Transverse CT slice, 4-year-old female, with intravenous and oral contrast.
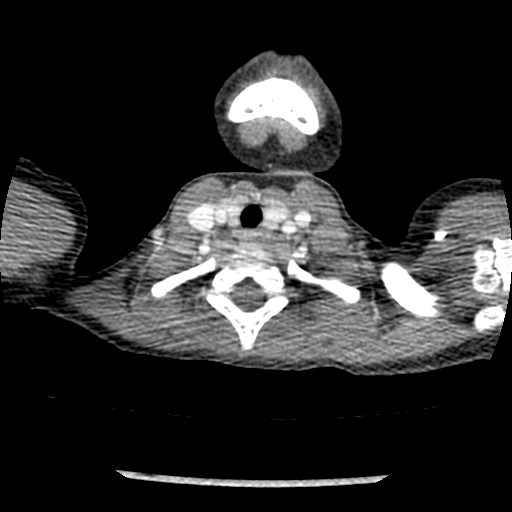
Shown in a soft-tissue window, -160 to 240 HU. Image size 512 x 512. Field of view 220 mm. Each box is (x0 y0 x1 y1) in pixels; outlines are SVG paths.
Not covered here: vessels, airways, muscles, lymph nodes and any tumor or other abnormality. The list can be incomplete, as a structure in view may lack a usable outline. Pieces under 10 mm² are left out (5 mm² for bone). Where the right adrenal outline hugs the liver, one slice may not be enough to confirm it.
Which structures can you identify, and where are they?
- Spinal canal: (232 283 263 309)
- Esophagus: (236 228 280 247); 1.3 cm²
- Bones: outline M211 257L214 259L215 262V266L213 269L179 283L159 297L153 295L152 288L155 284L173 275L197 266Z; outline M208 294L214 296L220 294L227 298L237 308L246 313L255 312L263 307L271 298L275 297H279L281 299L284 298L287 300V303L277 313L272 315L263 323L258 330L252 345L245 349L233 324L208 301Z; outline M238 260L248 264H261V266L265 270H270L272 267L276 268L283 279V284L281 286V289L283 291L270 293L266 292L264 291L265 288L250 275H247L234 283L229 291H210L215 288L213 281L216 275L226 266L230 270H235L238 267L236 265Z; outline M271 78L293 82L305 92L316 111L318 126L314 132L304 133L280 117L273 118L265 115L243 122H236L229 117L231 106L241 92L251 85Z; outline M291 262L317 280L336 279L343 284L353 287L358 291V299L351 303L347 302L342 297L327 289L318 282H310L299 279L295 273L290 274L288 272V267L291 264Z; outline M392 264L398 265L406 270L408 275L420 287L431 296L435 297L431 306L434 310L432 315H418L406 309L391 296L385 285L383 275L386 268Z; (473 237 511 292); (475 306 503 329)
- Skin surface: outline M268 51L290 52L303 57L316 69L332 93L341 116L342 143L331 180L349 212L374 234L384 238L397 236L428 196L453 182L482 178L501 190L510 206L507 210L511 229L510 306L492 348L483 357L433 371L389 376L359 375L336 369H256L155 357L118 348L70 322L19 305L1 295L0 237L4 211L1 206L22 166H37L75 189L87 213L83 262L89 268L103 267L129 251L158 221L187 183L220 170L228 163V153L214 118L216 97L234 71L251 58Z